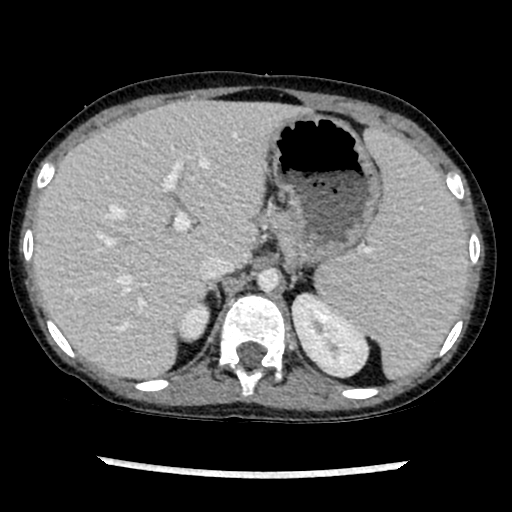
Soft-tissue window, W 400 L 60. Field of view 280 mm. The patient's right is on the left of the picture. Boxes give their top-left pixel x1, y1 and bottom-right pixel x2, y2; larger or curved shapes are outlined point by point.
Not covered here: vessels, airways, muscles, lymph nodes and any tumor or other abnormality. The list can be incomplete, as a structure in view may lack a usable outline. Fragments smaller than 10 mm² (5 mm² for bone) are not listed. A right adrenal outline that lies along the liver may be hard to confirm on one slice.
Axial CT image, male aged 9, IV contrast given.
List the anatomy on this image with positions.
| Label | Position |
|---|---|
| Spinal canal | outline [248, 342, 255, 342, 265, 350, 265, 354, 261, 359, 260, 363, 253, 368, 245, 367, 241, 363, 237, 353, 238, 349] |
| Liver | outline [190, 100, 274, 103, 306, 107, 313, 111, 289, 117, 271, 136, 266, 147, 265, 192, 254, 222, 259, 236, 250, 250, 251, 256, 244, 264, 209, 281, 179, 313, 172, 364, 164, 372, 149, 378, 115, 375, 91, 364, 73, 347, 40, 296, 33, 269, 38, 204, 62, 159, 79, 144, 145, 111] |
| Spleen | outline [372, 125, 408, 144, 433, 166, 463, 215, 468, 237, 465, 286, 450, 330, 422, 365, 393, 380, 387, 378, 382, 369, 380, 345, 330, 307, 316, 292, 313, 281, 319, 264, 358, 244, 378, 209, 382, 193, 381, 173, 363, 139, 364, 130] |
| Stomach | outline [312, 113, 340, 118, 352, 127, 377, 172, 379, 201, 362, 234, 351, 247, 304, 266, 297, 256, 295, 220, 288, 194, 273, 178, 274, 153, 270, 143, 287, 120] |
| Pancreas | outline [272, 209, 284, 210, 288, 212, 292, 217, 293, 246, 297, 267, 291, 267, 284, 261, 279, 234, 270, 227, 259, 224, 257, 222, 261, 212] |
| Right adrenal gland | x1=197 y1=283 x2=220 y2=308 |
| Left adrenal gland | x1=289 y1=275 x2=306 y2=289 |
| Right kidney | outline [198, 303, 203, 303, 207, 306, 209, 310, 209, 318, 202, 335, 198, 339, 190, 342, 183, 341, 180, 339, 178, 335, 178, 321, 180, 315, 186, 309] |
| Left kidney | outline [301, 293, 315, 294, 363, 336, 368, 346, 368, 355, 364, 365, 357, 372, 348, 377, 336, 377, 318, 367, 307, 355, 298, 337, 292, 315, 292, 303] |
| Bones | x1=23 y1=230 x2=33 y2=259; x1=37 y1=163 x2=54 y2=187; outline [49, 321, 53, 323, 65, 338, 74, 354, 73, 356, 66, 353, 52, 337, 48, 329]; x1=136 y1=379 x2=167 y2=391; outline [247, 296, 258, 296, 270, 301, 281, 314, 284, 327, 284, 346, 279, 378, 276, 376, 278, 369, 275, 366, 264, 366, 261, 362, 268, 351, 267, 348, 251, 339, 242, 341, 236, 346, 238, 361, 233, 367, 229, 363, 220, 363, 226, 316, 235, 302]; x1=236 y1=370 x2=261 y2=395; x1=342 y1=389 x2=377 y2=399; x1=440 y1=321 x2=461 y2=355; x1=446 y1=174 x2=463 y2=198; x1=469 y1=234 x2=480 y2=262 |
| Skin surface | outline [219, 70, 313, 76, 387, 92, 422, 112, 468, 165, 487, 204, 495, 236, 495, 280, 491, 302, 470, 349, 442, 381, 420, 398, 384, 415, 329, 423, 200, 420, 151, 415, 101, 398, 56, 366, 34, 337, 16, 300, 8, 261, 12, 209, 22, 177, 33, 157, 67, 121, 113, 90, 151, 78] |